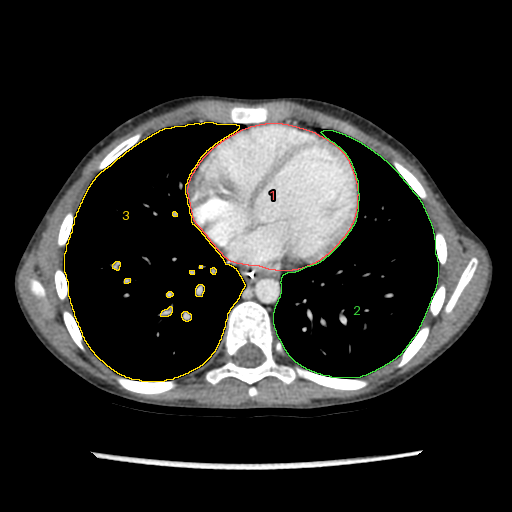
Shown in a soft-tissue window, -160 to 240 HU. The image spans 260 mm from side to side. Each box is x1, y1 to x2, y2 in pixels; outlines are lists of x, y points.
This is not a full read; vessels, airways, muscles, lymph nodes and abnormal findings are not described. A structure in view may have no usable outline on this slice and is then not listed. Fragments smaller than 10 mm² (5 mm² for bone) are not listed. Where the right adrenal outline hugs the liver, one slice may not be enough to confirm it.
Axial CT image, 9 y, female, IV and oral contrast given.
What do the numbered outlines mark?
1: heart
2: left lung
3: right lung
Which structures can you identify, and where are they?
- Spinal canal: x1=236 y1=343 x2=262 y2=367
- Right lung: outline [204, 122, 236, 124, 239, 128, 207, 150, 191, 171, 185, 185, 191, 221, 225, 263, 236, 268, 245, 286, 227, 314, 215, 351, 202, 365, 164, 381, 131, 379, 100, 360, 82, 336, 68, 296, 64, 272, 66, 244, 80, 203, 101, 171, 159, 130]
- Left lung: outline [323, 130, 345, 134, 386, 160, 422, 202, 435, 239, 437, 284, 419, 329, 400, 355, 360, 377, 331, 377, 301, 366, 288, 355, 273, 324, 282, 275, 322, 260, 346, 236, 356, 220, 359, 199, 356, 174, 346, 154, 320, 132]
- Heart: outline [265, 123, 288, 124, 326, 138, 345, 154, 357, 183, 356, 213, 345, 236, 320, 260, 298, 269, 275, 270, 230, 261, 192, 217, 187, 187, 202, 158, 236, 132]
- Esophagus: x1=243 y1=267 x2=259 y2=282
- Bones: x1=55 y1=271 x2=67 y2=298; x1=58 y1=214 x2=72 y2=244; x1=64 y1=312 x2=82 y2=347; outline [136, 135, 138, 136, 138, 138, 132, 145, 124, 150, 106, 166, 101, 168, 100, 167, 100, 164, 109, 153, 121, 143]; x1=120 y1=379 x2=172 y2=394; outline [242, 302, 258, 304, 266, 312, 271, 336, 271, 358, 275, 364, 294, 372, 295, 376, 289, 383, 275, 375, 266, 375, 251, 383, 232, 375, 222, 377, 215, 383, 207, 379, 206, 377, 210, 372, 219, 370, 228, 363, 237, 367, 256, 368, 267, 359, 263, 350, 253, 342, 244, 343, 232, 354, 228, 352, 226, 339, 230, 316, 238, 304]; x1=232 y1=108 x2=266 y2=122; outline [298, 370, 310, 372, 329, 378, 357, 380, 364, 382, 365, 384, 362, 387, 351, 390, 331, 388, 319, 384, 301, 375, 298, 372]; outline [397, 163, 406, 169, 418, 181, 425, 193, 423, 197, 420, 196, 413, 189, 397, 169, 395, 165]; outline [424, 328, 428, 330, 428, 334, 425, 341, 421, 347, 404, 364, 400, 365, 405, 351, 418, 333]; x1=431 y1=287 x2=445 y2=314; x1=436 y1=234 x2=446 y2=263; outline [474, 258, 476, 260, 476, 263, 474, 265, 475, 268, 472, 276, 464, 286, 451, 310, 446, 311, 446, 306, 452, 297, 462, 274, 472, 259]
- Skin surface: outline [203, 95, 319, 100, 365, 118, 401, 143, 423, 166, 489, 255, 491, 280, 487, 295, 462, 335, 430, 364, 393, 389, 364, 401, 318, 409, 187, 409, 149, 405, 104, 391, 57, 359, 29, 325, 15, 289, 18, 265, 38, 224, 84, 156, 114, 129, 164, 102]